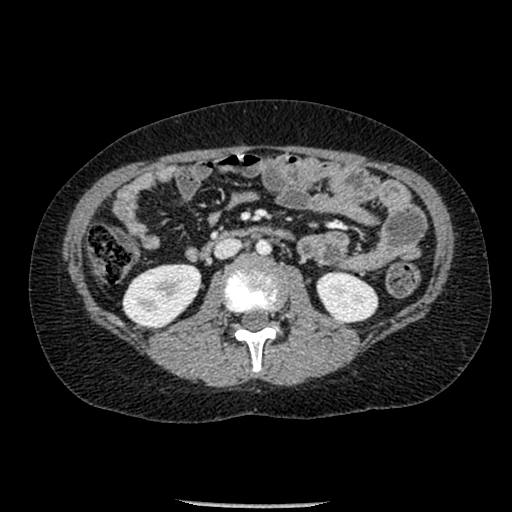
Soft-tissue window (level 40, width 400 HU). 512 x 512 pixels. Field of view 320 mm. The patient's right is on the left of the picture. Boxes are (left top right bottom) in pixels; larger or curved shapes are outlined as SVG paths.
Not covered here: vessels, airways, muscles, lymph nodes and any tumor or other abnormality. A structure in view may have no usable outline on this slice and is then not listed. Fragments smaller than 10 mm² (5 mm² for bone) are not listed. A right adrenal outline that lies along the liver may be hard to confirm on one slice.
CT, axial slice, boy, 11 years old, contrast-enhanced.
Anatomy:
- Duodenum: outline M254 226H269L284 229L289 231L294 238L291 239L280 235L262 232H251L241 237L233 236L217 241L212 247L210 255L205 259L201 258L200 256L203 248L220 233L229 230Z
- Small intestine: outline M243 153L261 156L297 154L341 162L362 168L380 180L392 179L401 183L426 217L425 229L418 243L420 256L414 259L398 256L363 271L346 270L309 259L300 253L296 243L310 232H341L348 239L347 252L358 254L380 241L382 229L360 224L342 215L284 206L271 197L260 174L251 178L230 171H217L204 179L189 202L182 199L172 178L143 188L136 212L159 238L161 245L157 248L143 246L114 212L112 205L117 192L146 171Z; (183 246 199 262); outline M249 190L257 191L259 197L257 199L238 203L230 207L221 214L216 223L211 228L208 226L206 216L221 210L227 204L230 195L233 192H244Z
- Large intestine: (87 220 140 284); (385 261 421 298)
- Right kidney: outline M171 264H186L198 270L200 283L191 301L174 319L162 326H144L128 318L123 310L122 301L131 282L148 270Z
- Left kidney: (316 272 377 321)
- Bones: (226 276 266 311); outline M268 327L273 328L275 330V336L272 338L268 337L263 341L261 347L260 369L255 371L253 369L254 366L252 363V355L248 343L245 340L238 339L235 333L240 329L255 333Z
- Skin surface: outline M254 99L317 102L377 120L404 134L431 154L468 196L485 242L491 310L487 329L474 356L460 375L437 395L406 407L313 419L245 415L206 423H164L90 405L70 391L51 368L34 328L28 276L38 226L56 193L92 157L128 132L204 106Z